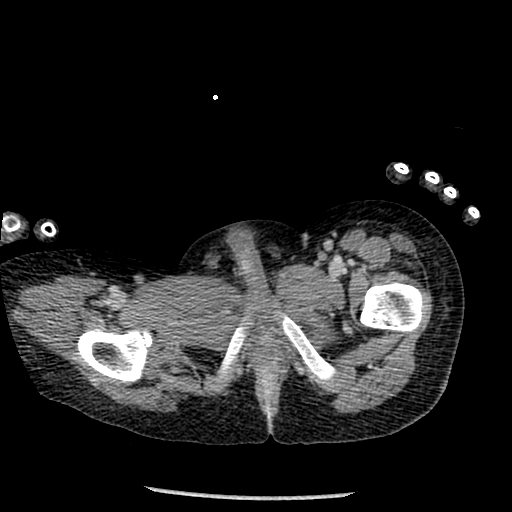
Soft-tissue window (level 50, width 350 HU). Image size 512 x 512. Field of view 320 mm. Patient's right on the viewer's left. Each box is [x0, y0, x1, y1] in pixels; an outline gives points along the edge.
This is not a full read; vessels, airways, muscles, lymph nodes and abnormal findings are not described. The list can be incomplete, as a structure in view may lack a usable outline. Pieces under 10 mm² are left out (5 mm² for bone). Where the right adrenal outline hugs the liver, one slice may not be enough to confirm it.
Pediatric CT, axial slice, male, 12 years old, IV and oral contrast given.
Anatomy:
- Right proximal femur: outline 88,331 118,336 131,332 148,334 151,338 151,343 145,354 141,375 134,380 122,380 106,375 91,366 82,356 78,346 80,337; 10.8 cm²
- Left proximal femur: outline 391,283 409,284 418,289 422,295 423,309 421,318 413,329 376,328 364,325 359,320 365,304 367,290 372,286; 10.1 cm²
- Other bones: [3, 214, 20, 231]; [41, 223, 54, 235]; outline 238,328 241,328 241,344 237,351 231,354 233,357 230,361 227,364 225,364 224,362 230,342; outline 286,317 299,327 317,353 324,361 333,368 333,372 329,377 321,378 305,362 299,350 284,330 283,322; [395, 165, 407, 173]; [425, 173, 438, 183]; [444, 187, 454, 197]; [469, 208, 477, 216]
- Skin surface: outline 358,200 388,200 420,214 450,246 463,283 463,322 445,389 423,416 400,431 367,441 319,445 266,441 213,446 158,441 102,423 58,403 45,396 32,379 14,339 1,298 0,266 1,261 34,244 30,241 1,241 1,219 4,216 17,214 33,222 51,222 56,228 58,243 65,247 108,250 155,266 168,267 176,263 199,238 222,226 265,219 300,227 334,206; [389, 164, 413, 182]; outline 425,172 436,173 446,180 455,190 456,198 453,201 444,201 428,190 417,177; [460, 204, 481, 227]